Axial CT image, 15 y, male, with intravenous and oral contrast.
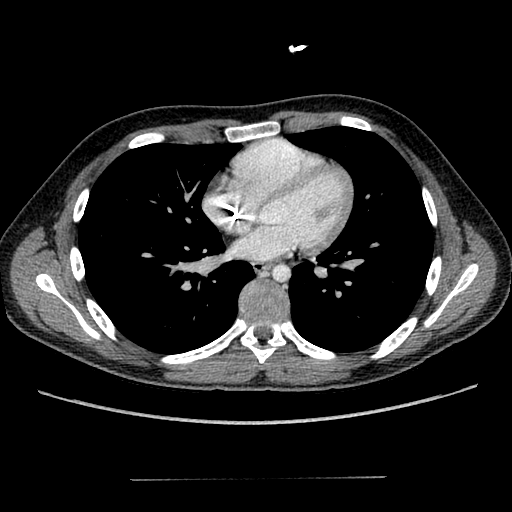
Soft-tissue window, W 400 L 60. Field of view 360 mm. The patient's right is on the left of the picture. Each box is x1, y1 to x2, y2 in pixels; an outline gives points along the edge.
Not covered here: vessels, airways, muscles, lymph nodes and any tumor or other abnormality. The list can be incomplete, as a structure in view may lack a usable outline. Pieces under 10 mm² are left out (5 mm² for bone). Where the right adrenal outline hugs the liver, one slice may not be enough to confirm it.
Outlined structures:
| Structure | Location |
|---|---|
| Right lung | outline [149, 144, 239, 145, 211, 177, 201, 196, 201, 211, 221, 236, 224, 249, 209, 255, 204, 247, 201, 250, 203, 255, 198, 259, 178, 260, 176, 263, 164, 261, 161, 266, 169, 270, 168, 277, 177, 272, 197, 274, 199, 279, 195, 288, 198, 291, 202, 279, 227, 262, 246, 262, 253, 276, 239, 290, 237, 312, 228, 328, 208, 343, 178, 353, 152, 351, 127, 337, 114, 324, 90, 290, 78, 241, 80, 222, 99, 177, 125, 152] with a hole [178, 174, 187, 190, 198, 179, 201, 181, 187, 204, 183, 201] with a hole [143, 251, 150, 251, 155, 256, 143, 258, 140, 255] with a hole [185, 279, 192, 284, 187, 292, 179, 288] |
| Heart | outline [273, 136, 280, 136, 304, 150, 333, 159, 351, 179, 353, 200, 347, 220, 331, 243, 314, 255, 293, 259, 245, 257, 233, 250, 202, 209, 202, 200, 210, 183, 232, 157, 249, 143] |
| Esophagus | x1=252 y1=262 x2=266 y2=272 |
| Spinal canal | x1=253 y1=324 x2=274 y2=341 |
| Left lung | outline [334, 126, 372, 132, 395, 150, 417, 181, 431, 226, 431, 259, 423, 288, 410, 311, 380, 341, 355, 351, 334, 351, 303, 337, 292, 320, 289, 291, 292, 270, 299, 264, 311, 264, 313, 274, 323, 280, 330, 268, 355, 272, 365, 261, 362, 257, 352, 257, 349, 249, 337, 263, 322, 265, 318, 262, 318, 257, 332, 245, 350, 218, 354, 207, 354, 181, 348, 170, 332, 156, 297, 145, 289, 139, 292, 134] with a hole [376, 240, 381, 244, 377, 248, 367, 247] with a hole [345, 279, 350, 279, 353, 283, 350, 286, 345, 286, 343, 284] with a hole [335, 288, 342, 292, 339, 299, 333, 294] |
| Bones | outline [42, 273, 47, 274, 52, 279, 55, 288, 59, 294, 67, 302, 70, 303, 79, 312, 84, 321, 99, 334, 98, 338, 92, 337, 84, 330, 75, 314, 63, 300, 55, 294, 43, 290, 36, 283, 36, 277]; x1=70 y1=248 x2=84 y2=279; outline [84, 190, 87, 190, 88, 192, 87, 201, 83, 209, 82, 215, 79, 219, 75, 220, 73, 218, 73, 209, 77, 199]; outline [88, 300, 94, 302, 110, 320, 113, 326, 114, 339, 108, 336, 96, 323, 87, 308]; x1=129 y1=133 x2=163 y2=147; outline [239, 319, 245, 323, 246, 331, 248, 328, 253, 327, 252, 333, 257, 340, 252, 345, 261, 350, 272, 347, 268, 343, 268, 340, 273, 337, 273, 326, 279, 326, 285, 322, 289, 322, 303, 339, 331, 352, 333, 357, 329, 359, 312, 357, 301, 351, 281, 330, 280, 333, 285, 343, 274, 346, 272, 353, 262, 363, 242, 343, 241, 338, 245, 334, 244, 331, 236, 335, 225, 347, 207, 357, 177, 364, 164, 361, 164, 358, 167, 356, 182, 354, 209, 344, 227, 332]; x1=226 y1=119 x2=278 y2=141; x1=341 y1=117 x2=370 y2=129; outline [412, 318, 416, 320, 413, 329, 397, 347, 384, 356, 372, 357, 379, 350, 382, 343, 387, 337, 401, 325]; outline [424, 189, 431, 196, 436, 210, 437, 220, 435, 224, 432, 223, 428, 216, 428, 212, 423, 198]; outline [472, 264, 475, 264, 477, 266, 477, 272, 473, 279, 464, 289, 458, 292, 448, 301, 437, 318, 427, 327, 424, 324, 425, 321, 440, 307, 447, 296, 455, 287, 462, 274]; x1=426 y1=257 x2=441 y2=294 |
| Skin surface | outline [314, 94, 358, 96, 401, 113, 431, 139, 487, 209, 510, 243, 510, 293, 499, 312, 480, 330, 415, 369, 373, 385, 318, 393, 234, 393, 177, 391, 131, 383, 62, 355, 27, 336, 12, 323, 1, 296, 1, 233, 65, 157, 91, 132, 116, 118, 147, 108, 188, 104, 242, 106] |